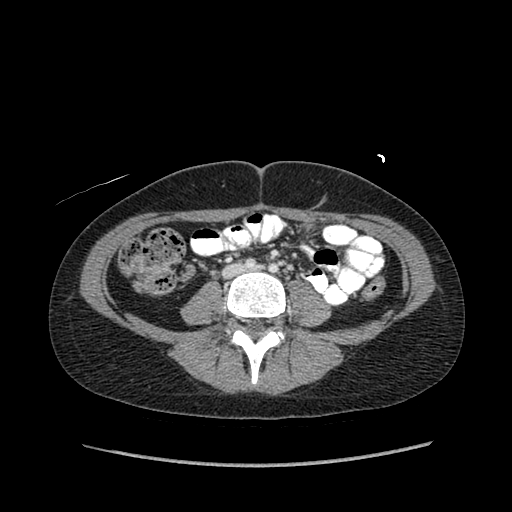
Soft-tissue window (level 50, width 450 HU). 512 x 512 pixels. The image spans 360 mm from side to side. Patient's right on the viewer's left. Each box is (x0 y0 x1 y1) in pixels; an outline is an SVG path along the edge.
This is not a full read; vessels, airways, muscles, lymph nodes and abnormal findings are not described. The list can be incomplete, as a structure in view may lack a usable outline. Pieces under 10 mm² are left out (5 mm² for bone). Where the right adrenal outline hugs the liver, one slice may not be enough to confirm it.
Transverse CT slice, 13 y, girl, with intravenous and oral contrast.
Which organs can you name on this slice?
Large bowel and small bowel.
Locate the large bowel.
Outline M162 226L179 232L185 243L183 257L171 268L179 275L185 265L190 264L194 266L195 273L188 280L178 284L171 292L152 297L138 293L131 287L133 279L122 274L118 268V255L120 248L127 240L143 238L153 229Z; (361 276 385 301).
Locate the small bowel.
Outline M254 211L274 214L286 222L287 225L277 236L266 243H255L246 248L210 255H199L192 249L190 236L194 230L207 227L221 231L226 226L240 224L244 216Z; outline M333 223L346 224L361 235L377 239L382 245L384 256L381 268L373 276L367 277L361 287L338 305L329 303L300 275L314 267L309 255L300 248V244L305 243L313 248L319 244L324 245L326 242L321 230Z.
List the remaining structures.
Bone: (227 273 285 317); outline M237 330L242 331L248 336L254 344L260 341L270 331L276 333L280 332L283 336L274 346L268 348L265 351L259 365L258 378L254 384L251 380L252 375L249 358L244 349L233 341V334Z
Body surface (skin): outline M227 160L257 165L298 160L334 166L372 182L420 214L444 243L463 294V338L448 372L418 395L380 409L324 417L247 421L141 409L105 398L76 382L54 352L48 324L54 279L71 244L100 214L141 188L184 168Z